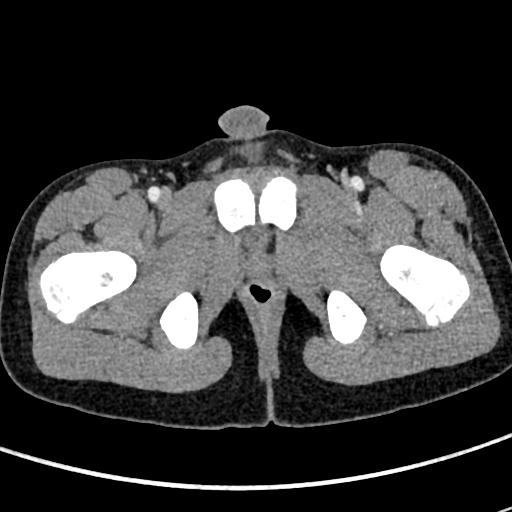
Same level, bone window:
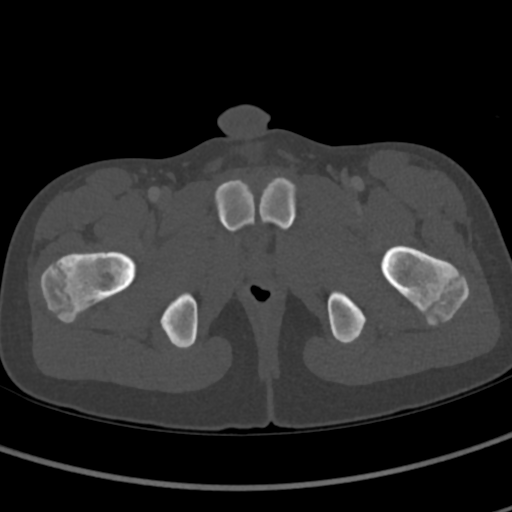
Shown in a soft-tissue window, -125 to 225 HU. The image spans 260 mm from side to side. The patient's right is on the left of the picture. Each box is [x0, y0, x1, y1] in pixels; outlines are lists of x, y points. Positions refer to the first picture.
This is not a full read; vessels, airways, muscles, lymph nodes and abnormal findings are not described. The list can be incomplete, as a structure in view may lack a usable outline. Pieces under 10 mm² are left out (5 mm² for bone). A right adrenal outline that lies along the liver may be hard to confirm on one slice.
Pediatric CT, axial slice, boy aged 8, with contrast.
On this slice:
Right proximal femur at outline 112,250 124,252 136,262 138,271 132,285 88,307 73,322 62,322 48,309 44,301 40,287 42,272 57,257 68,253. Urinary bladder: [241, 227, 271, 249]. Prostate at [242, 252, 273, 278]. Rectum at [245, 280, 274, 307]. The left proximal femur is at outline 396,244 413,246 447,260 465,275 470,293 451,320 438,326 429,326 422,314 385,280 380,270 381,258 386,249. Other bones: [160, 292, 198, 348]; [214, 179, 254, 231]; [259, 177, 295, 229]; [327, 290, 366, 343]. Skin surface: outline 239,106 256,108 277,127 324,144 415,144 443,154 462,168 483,194 510,248 510,372 426,406 363,421 313,428 172,429 89,415 42,401 22,390 1,369 0,284 1,264 16,226 31,201 52,181 81,166 116,159 165,158 185,152 209,139 222,117.